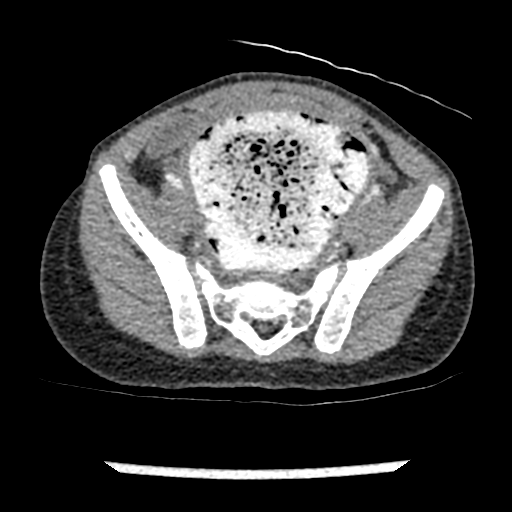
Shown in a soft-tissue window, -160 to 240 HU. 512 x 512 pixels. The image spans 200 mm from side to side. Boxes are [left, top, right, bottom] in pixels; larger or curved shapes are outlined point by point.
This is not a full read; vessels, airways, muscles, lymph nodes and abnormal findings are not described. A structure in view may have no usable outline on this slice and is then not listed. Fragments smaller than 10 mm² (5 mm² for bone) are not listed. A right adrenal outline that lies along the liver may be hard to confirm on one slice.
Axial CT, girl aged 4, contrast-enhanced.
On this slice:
| Organ or tissue | Where |
|---|---|
| Bladder | outline 264,92 286,92 309,98 340,112 347,118 347,121 317,109 293,104 243,105 222,111 204,121 179,148 167,157 154,162 145,156 144,149 149,137 159,125 169,118 242,96 |
| Rectum | outline 270,105 313,110 343,122 369,145 375,172 369,186 308,271 298,275 232,275 214,262 206,246 186,174 186,151 196,131 211,119 233,110 |
| Bone | outline 106,164 115,168 116,177 128,203 145,227 168,249 185,258 205,326 206,334 200,346 187,348 180,344 174,329 170,302 155,267 121,224 109,202 99,173; outline 196,263 206,269 218,286 225,290 262,281 296,296 305,294 313,286 317,275 326,268 336,264 338,272 335,282 326,293 326,300 306,329 272,352 260,355 212,317 202,292 204,280 196,273 with a hole 241,311 262,318 284,313 288,321 272,338 262,340 239,317; outline 431,184 443,191 443,198 435,215 418,236 382,266 372,278 354,310 349,330 340,348 332,353 321,351 316,346 315,337 332,294 347,271 346,263 371,255 397,235 415,213 |
| Body surface (skin) | outline 245,71 299,73 339,84 388,114 430,148 452,172 461,193 471,236 474,292 469,318 459,341 431,370 400,381 340,391 149,389 119,385 98,377 71,357 55,337 41,300 42,253 52,222 80,179 92,152 112,132 168,98 209,80 |